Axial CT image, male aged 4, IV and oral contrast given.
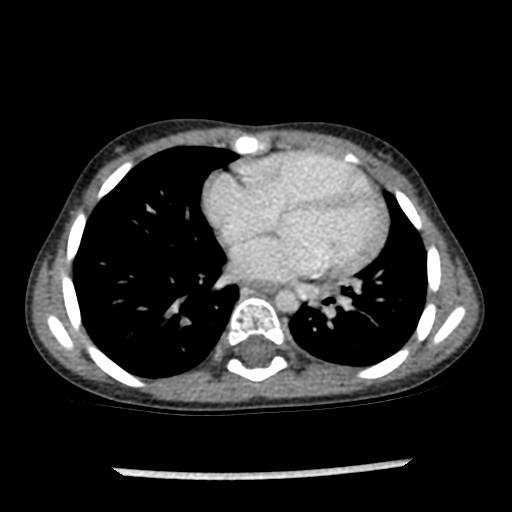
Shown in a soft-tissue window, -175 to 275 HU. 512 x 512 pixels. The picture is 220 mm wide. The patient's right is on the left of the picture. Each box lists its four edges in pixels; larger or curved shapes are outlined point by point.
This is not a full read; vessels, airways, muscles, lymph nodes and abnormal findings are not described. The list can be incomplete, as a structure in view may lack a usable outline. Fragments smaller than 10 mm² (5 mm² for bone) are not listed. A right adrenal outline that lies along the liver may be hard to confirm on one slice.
Outlined structures:
Spinal canal: left=241, top=335, right=274, bottom=367
Right lung: outline (188, 146) (221, 148) (236, 155) (232, 161) (208, 174) (201, 186) (199, 206) (225, 257) (209, 290) (213, 293) (235, 286) (238, 295) (219, 337) (199, 363) (173, 375) (144, 377) (116, 363) (91, 338) (82, 320) (74, 285) (74, 261) (88, 219) (99, 202) (144, 160) (170, 148) with a hole (183, 295) (186, 299) (180, 312) (192, 323) (180, 328) (178, 315) (166, 318) (164, 314) (172, 302)
Left lung: outline (388, 196) (394, 199) (414, 228) (425, 252) (425, 295) (419, 318) (402, 345) (375, 363) (351, 365) (328, 361) (297, 342) (290, 322) (305, 305) (319, 313) (332, 331) (340, 309) (346, 313) (360, 310) (354, 304) (354, 296) (363, 293) (366, 282) (360, 274) (380, 255) (390, 235) (392, 217) with a hole (379, 269) (384, 270) (379, 277) (383, 282) (376, 285) (370, 278)
Heart: outline (291, 149) (326, 154) (361, 171) (385, 205) (387, 229) (383, 242) (363, 266) (337, 279) (307, 277) (268, 283) (237, 277) (230, 273) (227, 252) (204, 209) (204, 186) (216, 170)
Esophagus: left=252, top=283, right=283, bottom=295
Bones: left=48, top=316, right=72, bottom=348; outline (64, 276) (70, 280) (75, 292) (80, 318) (77, 329) (75, 329) (72, 325) (65, 306) (62, 287) (62, 279); left=67, top=214, right=84, bottom=259; outline (89, 347) (93, 347) (98, 350) (117, 366) (135, 378) (142, 385) (128, 385) (105, 372) (91, 356) (88, 349); outline (126, 163) (129, 163) (130, 167) (124, 175) (110, 190) (103, 195) (99, 196) (99, 191) (104, 182) (118, 168); left=228, top=298, right=283, bottom=344; outline (275, 357) (282, 358) (286, 365) (275, 373) (259, 381) (254, 381) (244, 377) (231, 371) (228, 368) (229, 362) (233, 359) (237, 360) (246, 369) (267, 368) (270, 366); left=235, top=136, right=263, bottom=153; left=346, top=155, right=355, bottom=161; outline (403, 350) (407, 350) (407, 355) (404, 360) (391, 371) (375, 378) (365, 378) (360, 376) (360, 373) (364, 370) (382, 362); left=396, top=191, right=421, bottom=228; left=417, top=304, right=435, bottom=340; left=427, top=247, right=440, bottom=290; left=434, top=307, right=464, bottom=342
Skin surface: outline (172, 119) (240, 124) (329, 122) (362, 130) (395, 148) (427, 186) (479, 283) (483, 318) (469, 347) (437, 376) (399, 393) (347, 403) (265, 411) (163, 411) (106, 399) (63, 378) (39, 353) (26, 323) (25, 296) (34, 261) (74, 184) (91, 159) (109, 142) (134, 128)